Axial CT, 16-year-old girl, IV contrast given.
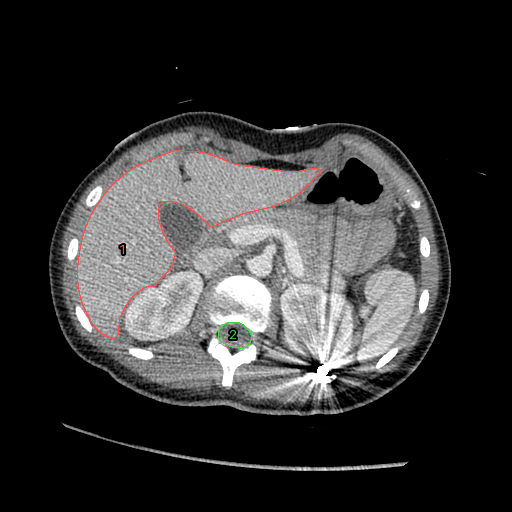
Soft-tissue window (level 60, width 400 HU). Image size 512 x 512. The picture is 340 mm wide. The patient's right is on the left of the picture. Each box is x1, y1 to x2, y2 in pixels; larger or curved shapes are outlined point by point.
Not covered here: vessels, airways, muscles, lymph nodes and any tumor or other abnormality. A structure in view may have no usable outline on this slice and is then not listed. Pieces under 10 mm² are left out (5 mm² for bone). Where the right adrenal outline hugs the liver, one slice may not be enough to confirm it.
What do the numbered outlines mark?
1: liver
2: spinal canal
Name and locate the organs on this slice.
- Spinal canal: outline [227, 322, 239, 322, 249, 330, 251, 334, 251, 340, 246, 347, 232, 347, 219, 340, 218, 330, 223, 324]
- Liver: outline [173, 150, 204, 152, 235, 164, 259, 168, 321, 170, 290, 199, 212, 226, 180, 203, 162, 202, 158, 207, 158, 218, 167, 241, 175, 251, 173, 263, 154, 286, 144, 287, 131, 298, 119, 318, 117, 337, 108, 337, 93, 326, 79, 295, 77, 264, 85, 226, 98, 201, 116, 180, 138, 164]; 80.2 cm²
- Gallbladder: outline [170, 203, 177, 204, 185, 208, 200, 219, 206, 226, 207, 232, 202, 241, 188, 252, 180, 251, 174, 247, 169, 241, 162, 226, 160, 209, 163, 205]; 7.1 cm²
- Spleen: outline [383, 269, 396, 269, 410, 274, 416, 290, 415, 306, 405, 328, 394, 344, 375, 359, 361, 363, 356, 355, 366, 320, 359, 314, 359, 309, 369, 305, 363, 288, 370, 275]; 17.2 cm²
- Stomach: outline [350, 155, 357, 155, 364, 159, 386, 181, 392, 196, 392, 206, 387, 213, 348, 214, 340, 211, 336, 206, 324, 212, 318, 212, 295, 204, 295, 201, 319, 175]; 17.5 cm²
- Pancreas: outline [277, 208, 303, 210, 316, 216, 314, 243, 317, 257, 342, 276, 346, 283, 343, 290, 337, 291, 304, 279, 304, 265, 296, 242, 291, 234, 281, 226, 268, 222, 253, 222, 226, 229, 228, 222, 232, 219, 262, 215]; 12.0 cm²
- Small intestine: outline [329, 213, 340, 213, 353, 218, 387, 217, 395, 226, 395, 244, 384, 257, 365, 271, 353, 276, 345, 275, 327, 263, 318, 253, 317, 221, 320, 216]; 17.2 cm²
- Right kidney: outline [182, 271, 194, 272, 202, 281, 201, 292, 187, 325, 173, 335, 156, 340, 140, 340, 129, 335, 124, 326, 124, 318, 132, 301, 147, 288, 157, 288, 168, 276]; 16.5 cm²
- Left kidney: outline [297, 283, 337, 293, 344, 297, 351, 307, 351, 343, 345, 359, 337, 367, 326, 367, 315, 359, 295, 353, 286, 343, 280, 295]; 21.3 cm²
- Bones: x1=67 y1=238 x2=78 y2=260; x1=75 y1=306 x2=92 y2=331; x1=86 y1=186 x2=101 y2=206; x1=129 y1=348 x2=152 y2=359; outline [213, 338, 215, 338, 219, 343, 225, 346, 231, 355, 251, 345, 253, 345, 256, 348, 255, 358, 248, 363, 240, 364, 236, 368, 230, 386, 225, 386, 222, 384, 222, 366, 219, 361, 213, 357, 208, 351, 210, 342]; outline [235, 275, 256, 279, 263, 284, 269, 292, 271, 299, 267, 315, 268, 319, 263, 331, 252, 331, 238, 322, 218, 324, 211, 319, 211, 314, 215, 315, 219, 313, 222, 316, 226, 316, 232, 312, 238, 314, 245, 314, 247, 312, 253, 320, 262, 317, 258, 310, 254, 313, 232, 298, 229, 299, 223, 294, 217, 293, 215, 288, 218, 284, 225, 278]; x1=309 y1=373 x2=335 y2=384; x1=375 y1=348 x2=397 y2=368; x1=412 y1=200 x2=419 y2=208; x1=418 y1=290 x2=429 y2=312; x1=420 y1=237 x2=430 y2=257
- Skin surface: outline [190, 110, 226, 114, 264, 128, 330, 122, 357, 124, 382, 134, 409, 160, 437, 210, 449, 252, 451, 284, 447, 305, 431, 345, 414, 370, 393, 389, 354, 409, 327, 415, 263, 415, 221, 404, 181, 407, 154, 401, 126, 388, 83, 359, 68, 343, 56, 316, 48, 273, 52, 236, 64, 206, 78, 185, 123, 139, 153, 122]